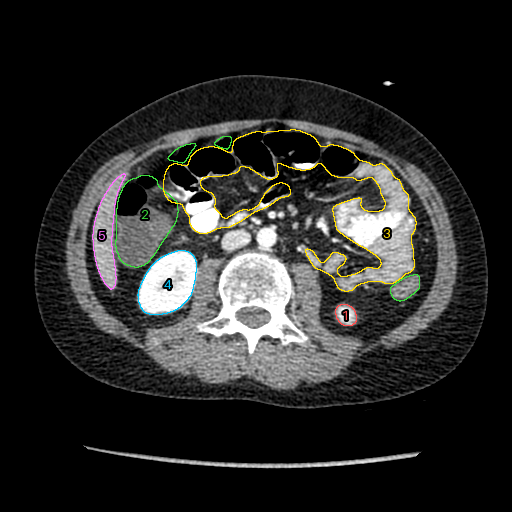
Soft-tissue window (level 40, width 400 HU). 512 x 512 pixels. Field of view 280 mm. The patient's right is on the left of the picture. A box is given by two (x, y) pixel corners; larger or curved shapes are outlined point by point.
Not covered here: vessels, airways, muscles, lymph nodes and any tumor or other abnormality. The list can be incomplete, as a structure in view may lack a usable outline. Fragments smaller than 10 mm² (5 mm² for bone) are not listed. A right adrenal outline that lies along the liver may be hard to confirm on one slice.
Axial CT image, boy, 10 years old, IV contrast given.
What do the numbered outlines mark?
1: left kidney
2: large bowel
3: small bowel
4: right kidney
5: liver
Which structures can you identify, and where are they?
Liver at outline (123, 173) (125, 176) (117, 192) (114, 205) (111, 245) (116, 279) (115, 285) (110, 289) (104, 283) (96, 265) (92, 234) (95, 217) (104, 194) (112, 182). The large bowel is at outline (140, 175) (155, 178) (158, 185) (176, 200) (178, 212) (174, 225) (150, 260) (144, 265) (134, 267) (123, 263) (116, 251) (116, 208) (124, 184); outline (190, 143) (195, 143) (196, 145) (184, 162) (177, 162) (169, 160) (167, 158) (178, 147); (214, 136)-(231, 149); (390, 274)-(419, 301). Right kidney at outline (177, 250) (190, 252) (196, 261) (195, 280) (191, 295) (180, 307) (173, 311) (162, 314) (144, 312) (138, 302) (137, 294) (146, 272) (160, 257). Small bowel at outline (290, 129) (310, 134) (321, 146) (338, 145) (353, 152) (360, 160) (373, 165) (382, 163) (399, 179) (408, 194) (408, 208) (416, 221) (411, 235) (414, 267) (410, 272) (393, 283) (368, 281) (344, 291) (337, 287) (330, 275) (315, 268) (306, 255) (307, 248) (323, 262) (332, 252) (343, 254) (346, 259) (337, 269) (341, 276) (380, 265) (374, 254) (336, 229) (332, 211) (336, 204) (358, 197) (365, 210) (381, 210) (385, 202) (371, 177) (361, 180) (337, 177) (320, 163) (305, 170) (278, 163) (278, 174) (272, 179) (244, 166) (228, 175) (204, 177) (200, 181) (201, 186) (213, 194) (214, 206) (225, 218) (256, 206) (276, 183) (285, 183) (290, 189) (288, 196) (241, 221) (207, 233) (195, 231) (182, 205) (165, 196) (163, 179) (168, 166) (173, 163) (186, 165) (196, 150) (214, 146) (230, 152) (233, 141) (245, 134). Left kidney at (335, 304)-(356, 325). The bone is at outline (248, 253) (264, 254) (283, 265) (292, 291) (283, 312) (307, 338) (304, 341) (283, 344) (279, 337) (264, 334) (259, 337) (251, 353) (246, 337) (238, 331) (215, 335) (197, 327) (204, 318) (218, 316) (223, 307) (219, 293) (221, 275) (234, 258) with a hole (245, 305) (265, 308) (271, 314) (271, 319) (261, 327) (249, 328) (234, 316) (234, 312). The body surface (skin) is at outline (235, 75) (301, 78) (358, 94) (387, 108) (416, 128) (454, 171) (481, 227) (487, 260) (487, 301) (472, 347) (445, 377) (420, 391) (392, 400) (289, 409) (237, 399) (173, 399) (123, 390) (82, 372) (55, 346) (39, 313) (34, 262) (42, 218) (58, 182) (89, 144) (132, 112) (182, 88).